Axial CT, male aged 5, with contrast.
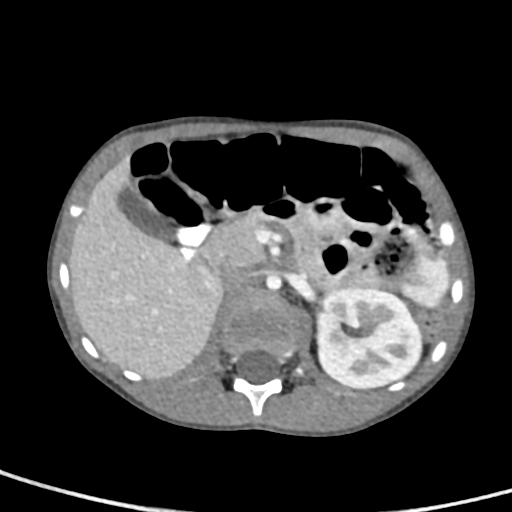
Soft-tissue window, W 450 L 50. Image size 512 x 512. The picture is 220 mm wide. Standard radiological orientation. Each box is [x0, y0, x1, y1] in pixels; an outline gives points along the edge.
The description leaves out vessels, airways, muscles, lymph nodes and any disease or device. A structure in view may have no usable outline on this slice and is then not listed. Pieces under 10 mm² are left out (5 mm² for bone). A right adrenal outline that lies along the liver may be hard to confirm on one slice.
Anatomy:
Liver: outline 124,158 126,176 113,196 114,211 139,234 174,250 180,256 195,291 217,305 210,332 200,351 184,367 164,377 146,376 103,354 82,324 74,303 71,251 76,229 86,213 94,187. Gallbladder at outline 124,183 130,184 138,195 155,212 175,224 177,228 177,236 173,240 155,240 139,232 124,221 114,207 116,194. Large intestine: outline 261,131 377,146 392,158 396,169 381,183 358,186 340,198 315,197 300,203 283,196 249,213 229,215 211,211 206,216 211,230 186,261 178,245 178,223 145,199 131,179 130,154 144,144 160,140 229,137; [372, 224, 419, 289]; [415, 309, 443, 343]. The duodenum is at outline 212,214 219,214 230,222 221,229 220,233 220,243 224,261 218,267 222,287 221,300 219,303 204,296 197,290 189,271 190,261 204,245 214,229 214,226 208,220; [298, 255, 315, 271]. Pancreas at [222, 219, 265, 267]. Spinal canal at [238, 351, 278, 383]. Small intestine at outline 396,172 408,176 420,188 441,240 448,285 435,307 414,303 399,292 416,271 421,254 420,240 402,223 388,225 371,252 370,267 375,287 345,286 325,294 309,277 317,269 316,257 310,253 295,254 294,240 283,223 251,217 261,206 282,198 299,204 316,199 340,200 358,188 378,186. Left kidney: outline 349,287 382,290 397,297 407,308 419,330 421,352 415,366 403,377 376,387 355,388 336,381 322,368 318,359 317,316 326,295. Skeleton: [60, 264, 68, 287]; [70, 206, 82, 216]; [82, 338, 97, 357]; [124, 370, 140, 380]; outline 237,378 245,380 252,385 262,385 274,379 278,379 281,384 281,389 276,393 270,394 262,404 261,413 259,415 255,415 249,398 244,393 234,389 234,382; [390, 382, 403, 390]; [432, 342, 445, 361]; [440, 223, 453, 244]; [452, 280, 462, 302]. The outer skin contour is at outline 197,116 230,117 265,124 332,119 363,121 402,134 427,156 462,221 473,261 475,297 471,322 459,353 445,374 426,393 387,419 338,436 308,437 261,430 203,430 170,423 143,411 107,387 79,361 56,318 47,279 50,239 65,195 87,160 119,132 142,124.